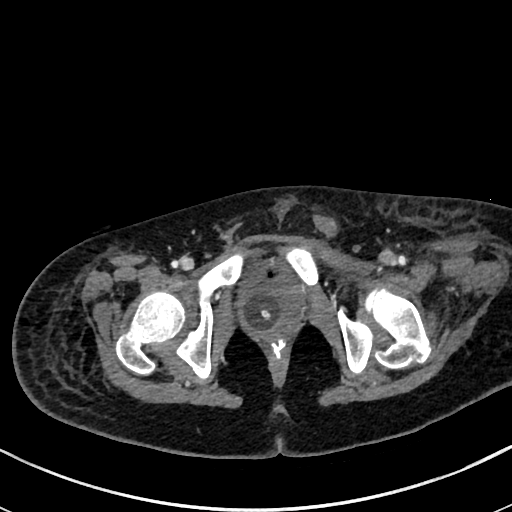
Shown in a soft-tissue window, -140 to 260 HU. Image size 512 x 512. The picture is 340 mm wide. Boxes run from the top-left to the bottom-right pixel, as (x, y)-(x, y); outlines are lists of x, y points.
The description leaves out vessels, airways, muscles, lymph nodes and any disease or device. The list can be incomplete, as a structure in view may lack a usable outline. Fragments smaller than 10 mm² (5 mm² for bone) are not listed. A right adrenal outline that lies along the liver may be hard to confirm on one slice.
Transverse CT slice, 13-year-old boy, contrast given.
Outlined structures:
- Upper right femur: outline (157, 293) (167, 293) (176, 297) (185, 310) (185, 320) (179, 331) (172, 337) (163, 341) (145, 342) (140, 345) (139, 349) (155, 366) (149, 373) (140, 373) (130, 369) (121, 361) (116, 352) (116, 345) (120, 337) (129, 331) (140, 304) (147, 297)
- Bladder: outline (274, 257) (283, 260) (295, 275) (302, 293) (302, 312) (297, 327) (291, 334) (257, 339) (248, 335) (238, 320) (238, 285) (248, 266)
- Rectum: (270, 338)-(289, 362)
- Gonad: (313, 215)-(328, 230)
- Upper left femur: outline (377, 288) (385, 289) (411, 302) (417, 310) (430, 346) (429, 353) (423, 362) (414, 360) (402, 367) (392, 368) (382, 364) (376, 358) (375, 353) (377, 351) (384, 352) (397, 341) (364, 308) (367, 296)
- Remaining bones: outline (232, 256) (239, 256) (241, 258) (241, 267) (237, 279) (233, 283) (218, 286) (207, 298) (212, 314) (209, 348) (210, 371) (206, 377) (201, 377) (177, 353) (177, 350) (187, 339) (188, 335) (197, 329) (200, 323) (202, 311) (200, 306) (200, 280) (210, 270); (287, 249)-(317, 284); (338, 311)-(371, 372)
- Body surface (skin): outline (298, 185) (467, 198) (510, 207) (511, 386) (404, 437) (318, 457) (272, 457) (249, 461) (183, 457) (120, 443) (57, 421) (28, 398) (18, 381) (12, 358) (14, 320) (31, 283) (57, 256) (93, 230) (104, 226) (127, 226) (248, 190)